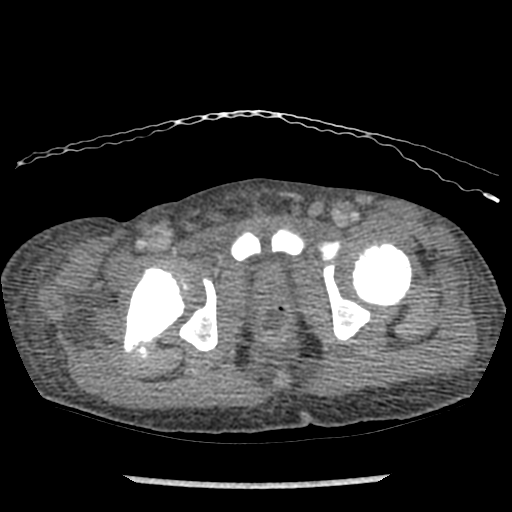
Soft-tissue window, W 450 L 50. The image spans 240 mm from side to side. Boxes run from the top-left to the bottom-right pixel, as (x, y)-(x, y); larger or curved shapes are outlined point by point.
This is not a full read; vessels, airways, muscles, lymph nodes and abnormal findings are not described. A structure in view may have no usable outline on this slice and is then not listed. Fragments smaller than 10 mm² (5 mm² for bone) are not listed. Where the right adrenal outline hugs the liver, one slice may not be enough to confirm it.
Pediatric CT, axial slice, boy, 4 years old, IV contrast given.
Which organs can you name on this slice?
Rectum, prostate, right proximal femur and left proximal femur.
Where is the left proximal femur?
Outline (377, 240) (390, 240) (403, 249) (407, 253) (413, 269) (413, 280) (408, 294) (400, 303) (390, 307) (379, 307) (365, 302) (356, 293) (352, 281) (352, 266) (358, 250) (364, 244).
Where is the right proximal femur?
Outline (150, 267) (177, 270) (187, 286) (189, 302) (183, 314) (151, 343) (144, 357) (130, 359) (124, 351) (122, 339) (126, 308) (136, 281).
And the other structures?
Rectum: outline (271, 303) (286, 304) (289, 313) (289, 327) (286, 333) (279, 339) (273, 341) (268, 339) (264, 334) (260, 321) (261, 307) (264, 304)
Prostate: outline (265, 263) (273, 263) (278, 265) (285, 274) (288, 292) (286, 296) (282, 299) (264, 299) (258, 297) (254, 293) (254, 273) (260, 265)
Other bones: outline (205, 278) (213, 285) (216, 295) (217, 329) (217, 343) (212, 349) (207, 351) (199, 350) (179, 334) (181, 327) (198, 309) (202, 308) (206, 303) (206, 291) (203, 283); outline (246, 232) (251, 233) (258, 239) (260, 251) (258, 253) (253, 253) (242, 260) (237, 260) (232, 255) (231, 248) (236, 240); outline (282, 229) (295, 234) (301, 239) (303, 242) (303, 247) (299, 253) (293, 255) (281, 250) (272, 250) (272, 237) (279, 230); (321, 242)-(339, 259); outline (329, 265) (333, 265) (334, 267) (333, 278) (340, 296) (345, 300) (356, 303) (367, 310) (370, 314) (369, 320) (346, 340) (339, 339) (333, 330) (332, 309) (323, 275) (324, 268)
Skin surface: outline (255, 178) (388, 194) (439, 213) (467, 235) (497, 284) (503, 301) (503, 317) (489, 359) (466, 396) (444, 408) (411, 419) (257, 434) (204, 435) (159, 433) (116, 425) (62, 406) (40, 391) (20, 354) (1, 302) (1, 266) (25, 241) (70, 220) (128, 218) (207, 188)